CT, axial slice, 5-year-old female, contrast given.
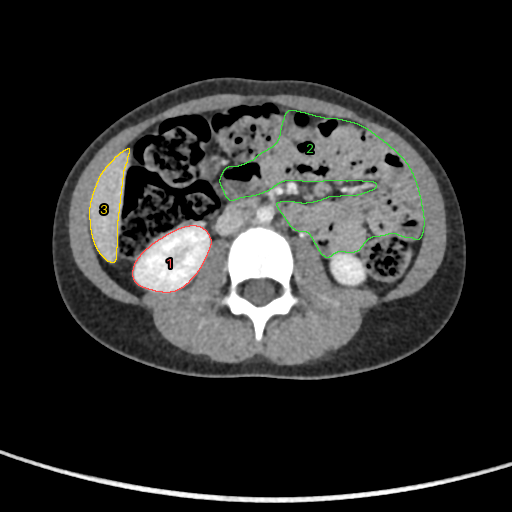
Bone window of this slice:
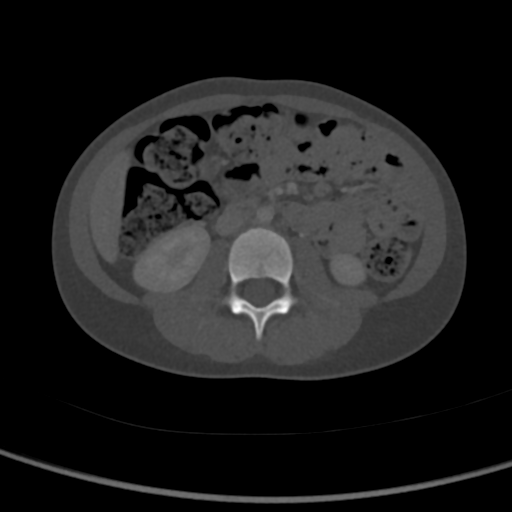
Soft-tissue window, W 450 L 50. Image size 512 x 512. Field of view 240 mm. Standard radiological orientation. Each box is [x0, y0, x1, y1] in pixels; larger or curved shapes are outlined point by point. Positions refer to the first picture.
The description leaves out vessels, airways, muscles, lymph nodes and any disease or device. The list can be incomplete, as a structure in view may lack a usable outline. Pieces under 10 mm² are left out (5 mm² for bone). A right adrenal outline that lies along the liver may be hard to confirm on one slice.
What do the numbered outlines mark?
1: right kidney
2: small bowel
3: liver
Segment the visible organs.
[{"structure": "liver", "location": ["outline 127,148 129,148 129,153 123,171 117,221 116,259 114,262 110,262 99,253 94,244 90,229 89,207 100,174 115,156"], "area": "area 5.9 cm²"},
{"structure": "large bowel", "location": ["outline 262,102 275,102 282,107 277,135 267,146 239,163 222,151 217,154 220,165 216,183 223,202 216,217 173,227 135,257 121,257 119,236 126,171 137,139 159,121 173,115", "[361, 235, 414, 282]"], "area": "area 34.6 cm²"},
{"structure": "right kidney", "location": ["outline 189,225 202,227 211,239 207,255 197,273 188,283 175,291 155,291 138,285 133,279 132,270 140,254 166,234"], "area": "area 8.1 cm²"},
{"structure": "small bowel", "location": ["outline 288,110 357,123 393,148 408,164 418,187 424,217 421,237 414,239 395,233 373,236 357,251 338,251 325,257 307,232 289,225 276,205 280,201 305,203 328,196 356,195 373,189 376,184 372,181 285,180 262,193 229,200 219,182 223,170 252,160 271,147 279,137"], "area": "area 35.9 cm²"},
{"structure": "duodenum", "location": ["[227, 198, 257, 216]"]},
{"structure": "left kidney", "location": ["[330, 253, 365, 286]"], "area": "area 2.1 cm²"},
{"structure": "bone", "location": ["outline 251,228 270,229 280,235 289,246 293,266 288,285 289,293 295,302 286,313 275,313 267,319 258,340 251,318 244,313 233,313 225,301 232,291 232,281 227,267 231,246 241,233 with a hole 265,276 279,281 284,286 285,292 281,297 263,307 256,307 235,293 234,287 238,282 249,277"]},
{"structure": "body surface (skin)", "location": ["outline 222,77 297,80 329,86 390,115 432,152 451,183 461,212 465,270 461,292 450,317 427,343 395,362 340,377 200,377 166,371 130,359 97,341 75,320 58,288 52,254 56,206 73,166 104,130 135,108 181,86"]}]